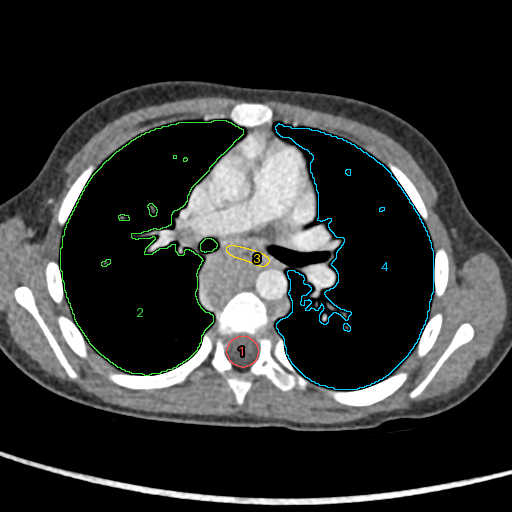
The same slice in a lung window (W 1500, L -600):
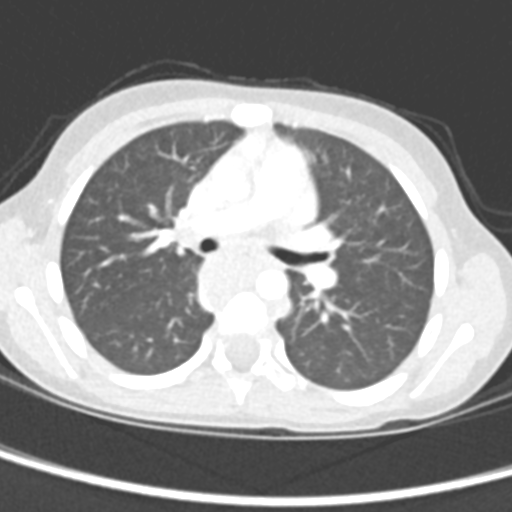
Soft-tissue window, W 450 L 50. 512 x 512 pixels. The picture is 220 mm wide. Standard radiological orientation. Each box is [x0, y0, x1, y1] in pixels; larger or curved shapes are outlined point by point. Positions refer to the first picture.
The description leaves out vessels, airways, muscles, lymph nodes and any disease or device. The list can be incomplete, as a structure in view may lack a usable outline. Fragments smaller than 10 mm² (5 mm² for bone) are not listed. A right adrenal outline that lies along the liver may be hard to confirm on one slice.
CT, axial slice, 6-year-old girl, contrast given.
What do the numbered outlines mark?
1: spinal canal
2: right lung
3: esophagus
4: left lung
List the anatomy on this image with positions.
Spinal canal: [226, 336, 258, 367]
Right lung: outline 213,120 231,122 243,129 243,134 191,188 185,204 172,213 170,225 131,234 136,239 155,237 145,249 145,254 175,244 179,255 189,249 202,258 196,274 195,295 200,306 213,315 213,322 201,336 197,350 176,367 149,375 125,371 89,343 74,319 60,270 60,248 66,223 92,175 131,140 155,128 178,122; [200, 238, 217, 252]
Left lung: outline 278,123 342,138 373,157 397,181 429,236 433,250 433,292 425,324 408,355 388,375 370,385 357,389 334,389 311,381 291,363 284,339 276,328 276,323 292,311 288,270 303,275 303,282 311,287 301,297 302,305 304,300 311,301 305,309 317,310 321,303 323,305 319,315 322,323 325,324 333,312 346,320 351,313 334,305 324,294 338,281 338,274 331,263 344,239 336,237 329,229 330,218 317,220 318,193 310,172 313,156 290,138 280,136 275,129
Heart: outline 254,139 275,140 291,146 299,152 307,169 314,212 306,225 288,236 258,239 235,234 221,223 212,207 210,181 217,163 239,144
Thymus: [253, 131, 270, 137]
Esophagus: outline 229,245 240,246 260,252 268,257 269,262 264,266 259,266 243,259 234,257 226,251 226,247
Bones: outline 19,287 26,287 32,293 34,303 40,317 56,341 66,361 75,373 75,377 71,377 61,364 37,320 26,308 16,300 14,293; [46, 262, 62, 302]; outline 89,168 91,168 91,171 85,183 79,192 67,217 61,223 58,220 58,215 65,197 77,179; outline 61,317 68,319 80,333 85,347 84,356 81,356 76,353 70,347 63,336 59,324 59,319; outline 205,336 207,336 210,340 210,350 205,358 179,382 160,388 130,388 116,383 110,377 114,374 130,376 156,376 169,372 191,359 200,349; [212, 341, 231, 372]; [218, 292, 267, 333]; [228, 379, 250, 403]; [232, 104, 271, 125]; outline 264,339 269,340 270,342 269,354 271,358 286,375 290,375 293,377 294,384 289,389 284,390 277,386 265,374 255,374 251,370 252,366 257,361 260,355 260,341; [275, 340, 292, 370]; outline 402,373 405,374 406,377 398,388 383,399 369,405 349,405 338,401 334,397 335,393 346,393 362,390; outline 391,166 397,168 404,174 414,186 425,207 427,214 425,217 420,213 400,183 392,171; outline 466,323 469,324 473,329 473,335 471,339 458,346 444,360 425,387 416,396 412,397 410,394 428,376 451,343 458,329 463,324; [418, 314, 441, 355]; [435, 250, 448, 295]
Skin surface: outline 176,80 343,96 382,108 414,127 440,154 476,219 510,250 510,356 472,394 445,411 347,431 220,427 129,417 64,398 1,356 1,201 21,190 37,174 64,132 88,109 130,88